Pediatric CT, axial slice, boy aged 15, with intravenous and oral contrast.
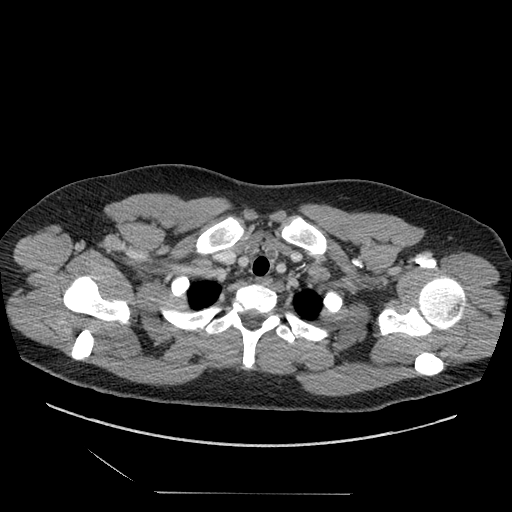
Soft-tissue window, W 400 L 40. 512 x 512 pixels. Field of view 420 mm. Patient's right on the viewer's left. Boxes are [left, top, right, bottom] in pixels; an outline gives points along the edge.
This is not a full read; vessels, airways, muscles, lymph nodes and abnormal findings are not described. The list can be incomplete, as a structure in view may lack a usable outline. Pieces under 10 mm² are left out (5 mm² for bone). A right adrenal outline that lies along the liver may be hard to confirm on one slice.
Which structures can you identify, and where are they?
[{"structure": "right lung", "location": ["outline 199,282 212,282 216,284 219,287 219,293 212,303 204,307 195,308 192,306 190,302 188,292 195,284"]},
{"structure": "spinal canal", "location": ["outline 249,309 257,309 262,313 263,322 260,325 250,327 242,322 242,314"]},
{"structure": "esophagus", "location": ["outline 254,276 268,276 273,278 273,281 271,284 267,286 256,282 253,279"]},
{"structure": "left lung", "location": ["outline 307,290 318,296 321,302 319,310 316,315 310,319 301,315 296,310 294,305 294,299 296,296"]},
{"structure": "skeleton", "location": ["outline 84,276 88,276 94,282 102,299 109,302 115,300 125,302 129,310 129,316 125,322 118,319 105,320 88,313 74,311 65,304 63,299 66,291 78,278", "outline 84,330 89,331 93,338 93,345 91,351 87,356 77,359 73,357 71,353 76,339", "outline 253,285 272,291 276,296 275,303 268,311 261,312 254,307 246,312 239,313 241,325 253,332 258,330 271,315 277,316 279,322 258,338 254,349 254,360 250,367 247,367 243,362 242,333 233,324 222,333 210,333 206,330 207,323 194,329 181,328 170,322 163,313 164,310 195,313 217,308 218,311 211,318 211,322 222,318 233,309 233,301 239,289", "outline 183,276 187,278 189,284 180,295 176,296 173,294 171,289 172,283 176,279", "outline 230,217 234,219 243,230 242,234 233,245 228,248 219,249 209,253 202,253 198,251 196,246 198,238 207,229", "outline 287,314 291,314 299,320 320,330 323,330 326,335 319,340 311,339 307,341 295,337 292,342 288,341 280,336 276,331 280,326 284,326 290,331 292,329 286,316", "outline 296,218 301,218 306,223 313,226 325,238 326,246 325,250 321,254 314,254 309,250 286,240 282,236 282,230", "outline 330,292 334,293 341,299 340,308 334,312 330,311 324,303 324,298", "outline 411,308 414,308 431,328 429,332 424,335 410,335 402,331 393,331 386,334 383,334 381,332 379,317 382,312 387,309 392,309 396,313 403,315 406,314", "outline 422,353 430,353 434,355 442,362 442,368 436,373 432,374 419,372 415,368 415,359", "outline 440,278 448,278 457,283 467,295 469,302 469,306 462,313 461,317 446,328 438,327 430,322 420,309 419,303 420,293 423,288 428,283"]},
{"structure": "outer skin contour", "location": ["outline 156,164 198,166 254,184 370,180 433,200 485,224 498,235 510,254 511,271 503,319 483,371 475,381 442,393 372,411 322,413 212,407 121,397 74,385 31,365 20,353 2,295 1,236 29,208 63,186"]}]